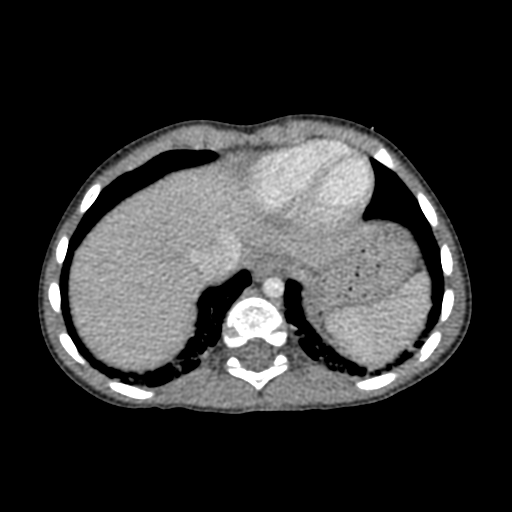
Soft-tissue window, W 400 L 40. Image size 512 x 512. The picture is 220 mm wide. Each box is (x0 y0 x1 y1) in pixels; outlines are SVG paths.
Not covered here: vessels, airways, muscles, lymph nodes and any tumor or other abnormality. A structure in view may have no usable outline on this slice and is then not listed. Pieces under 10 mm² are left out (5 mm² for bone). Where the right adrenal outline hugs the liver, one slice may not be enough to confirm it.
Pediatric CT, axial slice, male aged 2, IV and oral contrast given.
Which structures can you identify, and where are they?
Right lung: outline M170 150H208L215 156L208 162L170 171L120 200L90 228L72 253L67 269V310L75 335L89 355L87 356L70 330L61 291V278L70 240L83 216L104 188L119 176Z; outline M92 360H95L106 367L116 370L126 376L124 378L117 375L111 376L96 366Z; (146 365 174 385); outline M243 270L248 273L250 282L226 310L221 322L219 337L215 343L208 345L201 352L196 351L187 358L181 357L180 354L189 340L196 334L199 316L198 301L204 291L208 288L224 284Z
Liver: outline M253 150L262 151L247 171L245 191L252 206L264 218L318 233L337 232L362 220L372 226L320 266L312 267L287 255L264 254L246 260L227 275L205 285L195 298L191 333L179 349L159 365L131 368L100 358L82 337L71 306V273L84 241L109 213L160 180L178 172L208 166L225 154Z
Spinal canal: (241 339 271 370)
Heart: outline M317 139L340 142L368 160L372 184L360 214L342 227L314 229L263 213L250 191V177L257 163L272 152Z
Left lung: outline M289 281H293L298 285L299 305L301 307L303 317L312 330L319 337L320 342L328 349L326 352L318 355H312L308 353L301 344V340L305 338V334L300 330V328L297 325L288 320V307L286 304V300L284 298V294L286 291V285Z; outline M373 161L394 173L411 193L429 225L439 250L443 290L439 312L432 322L429 321V317L434 305L433 281L415 234L409 227L394 219L367 215L376 187Z
Stomach: outline M383 224L401 226L412 237L418 255L411 273L397 287L378 297L342 303L327 310L317 309L308 295L311 278L346 253L360 238Z
Spleen: outline M421 272L427 275L430 288L425 319L414 337L392 358L378 364L358 359L347 353L326 331V318L335 311L378 302Z
Bones: (48 283 60 311); (56 237 67 262); (60 333 83 363); (80 184 99 211); (110 382 152 398); (225 297 285 346); outline M279 355H282L286 359L284 362L286 368L281 373L270 378L260 388H256L245 379L230 373L229 369L231 367L227 363L228 360L233 357L238 361L241 368L247 371L258 373L272 367L274 365L276 358Z; (357 373 395 389); (375 149 393 167); (418 193 437 225); (420 332 440 361); (441 245 452 274); (441 290 453 320)
Skin surface: outline M296 114L334 116L375 131L406 158L435 197L461 248L470 285L469 322L453 353L432 373L389 397L330 409L215 413L179 408L125 407L100 399L75 382L55 360L44 338L39 314V289L44 261L54 234L87 180L126 145L179 122L212 120L245 124Z